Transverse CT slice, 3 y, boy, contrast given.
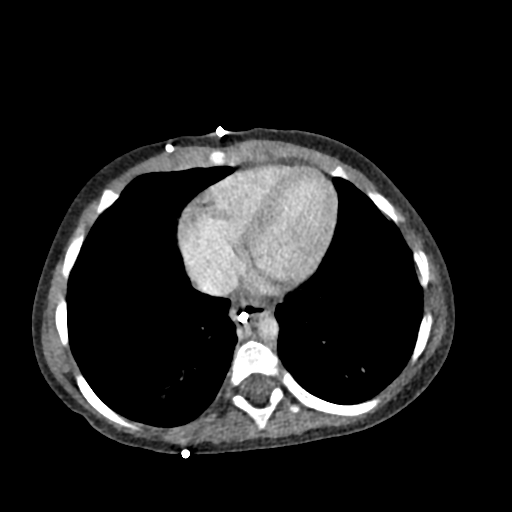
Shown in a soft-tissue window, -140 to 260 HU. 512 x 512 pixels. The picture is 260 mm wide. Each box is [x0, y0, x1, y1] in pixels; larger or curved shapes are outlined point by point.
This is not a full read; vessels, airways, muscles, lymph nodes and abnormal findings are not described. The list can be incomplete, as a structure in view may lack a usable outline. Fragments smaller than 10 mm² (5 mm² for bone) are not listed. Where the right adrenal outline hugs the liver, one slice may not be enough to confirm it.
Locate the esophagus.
Outline 241,302 260,303 263,304 267,309 266,312 257,320 251,328 240,327 235,322 232,316 233,308.
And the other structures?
- Right lung: outline 215,166 228,166 232,171 200,191 185,205 177,218 175,240 191,286 204,294 229,301 228,315 235,326 237,338 231,361 213,400 191,421 172,427 135,421 113,410 94,392 72,354 66,300 70,272 96,220 133,179 150,172
- Heart: outline 271,163 308,164 331,182 337,198 336,218 321,260 307,278 273,299 217,296 198,290 188,278 178,240 178,224 183,210 201,192 234,172
- Vertebral canal: outline 253,374 263,374 273,379 276,383 268,397 268,400 265,403 259,404 249,401 243,397 239,391 239,385 247,377
- Left lung: outline 338,178 364,194 398,230 411,254 421,289 421,318 407,361 381,390 356,403 335,403 308,391 285,366 278,351 281,326 276,308 290,294 304,289 332,243 338,225 339,198 335,184
- Bone: outline 62,300 65,303 66,310 67,340 64,344 60,339 55,321 56,309; [62, 236, 82, 276]; outline 79,376 83,378 94,394 111,411 132,427 120,424 100,413 86,399 82,393 78,385; [97, 190, 117, 212]; [211, 152, 223, 163]; outline 249,341 260,343 269,349 277,360 275,365 277,371 274,374 251,372 237,384 234,384 232,381 232,373 237,352 244,344; outline 276,388 278,388 281,391 282,396 275,404 263,427 260,427 256,420 248,412 236,405 233,399 235,396 238,395 241,396 253,408 263,409 271,405 270,397 272,392; outline 287,373 306,392 326,402 343,406 358,405 366,402 371,402 374,400 376,400 376,403 367,411 356,415 334,414 307,406 284,383 283,378 284,375; [332, 167, 345, 177]; [369, 193, 397, 220]; [414, 252, 428, 285]; [414, 316, 431, 358]
- Body surface (skin): outline 251,128 301,130 332,138 369,159 394,183 429,229 447,266 455,311 449,351 432,381 412,402 384,421 354,433 282,447 196,455 164,453 116,441 94,428 57,396 36,359 32,310 54,236 80,189 118,156 170,138 214,130